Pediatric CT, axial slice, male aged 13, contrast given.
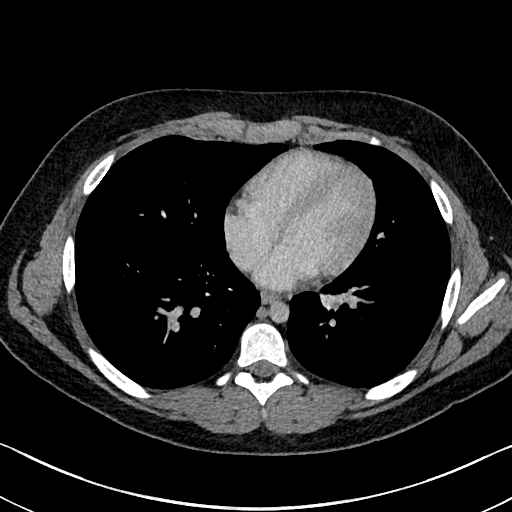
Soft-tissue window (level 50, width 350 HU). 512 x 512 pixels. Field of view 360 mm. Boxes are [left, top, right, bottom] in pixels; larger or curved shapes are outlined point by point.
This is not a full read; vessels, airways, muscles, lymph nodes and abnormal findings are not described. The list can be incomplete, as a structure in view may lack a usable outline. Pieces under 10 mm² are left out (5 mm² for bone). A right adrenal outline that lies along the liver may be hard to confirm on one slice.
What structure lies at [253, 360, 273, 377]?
Vertebral canal.
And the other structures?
- Right lung: outline 165,136 243,146 271,144 273,156 237,188 223,213 227,256 259,293 259,304 253,316 241,330 229,358 216,371 186,385 151,387 135,381 112,363 84,325 76,297 76,229 90,195 108,171 129,152 with a hole 161,209 166,212 165,220 159,214 with a hole 177,303 186,307 185,314 179,318 182,322 180,330 171,332 163,344 165,319 153,318 155,307 161,305 169,310 with a hole 193,305 202,309 197,318 187,315
- Heart: outline 298,148 340,157 360,169 373,187 373,219 362,248 333,279 318,288 283,292 266,290 255,285 228,253 226,208 233,196 272,160
- Esophagus: [261, 292, 281, 304]
- Left lung: outline 339,140 376,146 406,162 427,185 449,241 449,272 441,306 429,334 406,365 374,385 347,385 323,377 305,367 288,342 290,301 298,294 312,292 319,297 321,306 332,315 318,325 326,324 330,328 337,327 336,313 343,305 348,310 356,310 360,303 370,306 375,301 357,293 368,288 369,283 352,285 338,293 323,290 344,273 364,249 376,221 378,203 374,181 357,163 320,147 with a hole 381,229 386,238 376,240 375,235
- Bone: [62, 238, 74, 290]; outline 109,156 112,156 112,160 109,167 98,183 88,193 85,193 84,184 86,179 96,166; outline 90,350 100,355 119,372 138,385 147,394 147,397 138,397 132,395 117,386 96,365 92,359; [218, 375, 228, 384]; outline 241,372 248,373 256,384 270,383 279,373 289,377 292,380 292,382 290,384 282,385 277,388 267,397 262,404 248,388 236,383 235,379; [238, 324, 286, 366]; [298, 375, 306, 382]; outline 411,371 415,372 414,376 403,388 394,394 380,399 370,399 366,396 371,389; outline 432,182 434,182 441,189 449,202 452,211 452,218 450,222 443,217 440,211 432,191; outline 456,270 459,271 460,277 458,296 453,311 447,323 443,326 442,306 444,297 448,283; outline 501,279 503,279 504,281 503,284 494,296 487,303 477,309 464,322 460,323 458,320 469,305 487,289
- Body surface (skin): outline 166,88 255,92 365,90 409,100 448,122 472,145 511,197 511,375 434,417 385,439 323,453 235,455 180,447 129,429 69,397 29,370 0,343 1,218 52,147 85,116 119,98